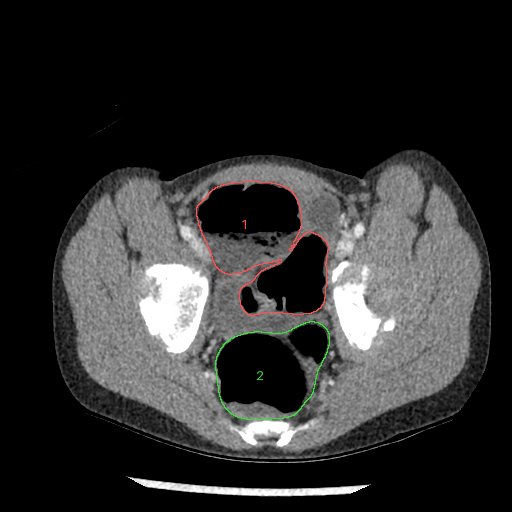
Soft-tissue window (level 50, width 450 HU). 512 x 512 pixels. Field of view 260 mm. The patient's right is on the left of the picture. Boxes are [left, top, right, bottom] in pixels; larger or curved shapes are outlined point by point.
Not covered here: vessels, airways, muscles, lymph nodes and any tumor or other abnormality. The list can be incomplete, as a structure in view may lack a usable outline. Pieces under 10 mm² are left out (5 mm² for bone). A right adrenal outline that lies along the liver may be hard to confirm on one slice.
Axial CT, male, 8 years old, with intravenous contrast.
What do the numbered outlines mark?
1: large intestine
2: rectum
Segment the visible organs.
- Large intestine: outline 242,181 271,182 291,190 301,213 301,226 293,243 308,231 326,241 325,297 316,311 250,315 242,309 240,288 280,259 233,274 224,273 215,266 198,225 196,207 215,187; 32.5 cm²
- Urinary bladder: outline 231,276 244,277 244,280 237,289 237,302 240,310 246,316 256,317 273,313 296,317 309,317 282,330 256,329 225,333 219,327 216,320 215,300 220,281; outline 316,192 325,192 333,196 338,201 336,227 333,237 329,241 308,224 304,214 304,206 306,201 312,194; 8.9 cm²
- Rectum: outline 309,321 318,322 327,329 329,345 317,371 313,392 301,408 294,415 283,418 246,419 231,414 221,402 215,370 216,356 223,344 243,333 281,333; 22.2 cm²
- Bones: outline 155,264 180,264 195,270 207,280 207,296 197,331 189,346 179,353 169,351 162,339 148,330 140,310 140,302 144,298 158,295 159,288 156,281 146,277 146,271; outline 263,420 273,422 284,422 293,430 293,435 289,441 284,445 278,444 280,436 272,431 267,433 256,434 254,436 255,442 253,444 247,442 241,436 240,431 253,422; [332, 262, 347, 280]; outline 364,268 366,268 367,269 367,274 366,275 365,278 362,281 365,286 365,287 364,288 364,290 363,291 363,301 364,302 366,307 376,317 377,317 382,323 384,323 387,320 389,320 390,319 391,319 392,320 393,320 393,321 394,322 394,324 393,325 393,327 389,330 385,330 383,328 383,327 381,324 377,329 377,331 371,341 371,344 366,349 361,349 356,345 355,345 354,344 352,344 349,342 346,335 344,333 344,332 340,325 340,321 339,320 338,315 336,312 336,307 335,306 335,303 334,302 334,289 337,286 341,286 346,283 360,283 363,280 363,277 362,276 362,270
- Skin surface: outline 405,150 430,154 451,173 475,215 489,260 491,326 487,359 473,389 453,414 348,455 292,463 246,462 202,455 130,429 89,410 71,393 62,376 54,343 54,260 70,216 88,190 103,176 129,166 173,176 227,158 257,154 288,156 355,174